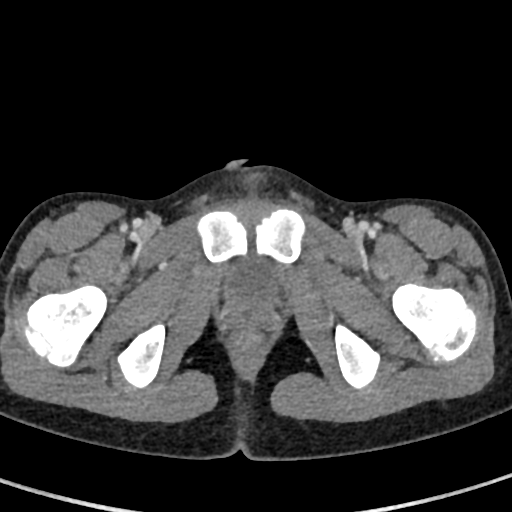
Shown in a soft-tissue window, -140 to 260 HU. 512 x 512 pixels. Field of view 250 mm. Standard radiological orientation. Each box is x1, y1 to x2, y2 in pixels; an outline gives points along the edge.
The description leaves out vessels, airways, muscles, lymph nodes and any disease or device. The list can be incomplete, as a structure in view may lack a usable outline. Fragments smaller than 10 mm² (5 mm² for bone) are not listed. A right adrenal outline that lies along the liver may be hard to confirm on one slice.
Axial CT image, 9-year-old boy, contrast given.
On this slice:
Urinary bladder at x1=225 y1=255 x2=275 y2=301; 4.7 cm². Rectum: x1=228 y1=332 x2=265 y2=368; 2.6 cm². The prostate is at x1=224 y1=301 x2=273 y2=330; 3.2 cm². Right proximal femur at outline [84, 285, 94, 285, 103, 290, 107, 298, 107, 309, 80, 348, 75, 361, 66, 367, 53, 365, 39, 355, 27, 339, 24, 329, 28, 323, 28, 309, 35, 300, 45, 294, 61, 294]; 11.2 cm². Left proximal femur: outline [406, 283, 453, 289, 460, 293, 472, 309, 476, 320, 475, 335, 469, 347, 460, 356, 444, 362, 434, 361, 428, 349, 397, 318, 392, 309, 392, 294, 398, 286]; 11.1 cm². Other bones at x1=118 y1=324 x2=164 y2=387; x1=198 y1=211 x2=246 y2=262; x1=256 y1=209 x2=304 y2=263; x1=335 y1=325 x2=379 y2=388. Skin surface: outline [232, 162, 281, 168, 348, 200, 424, 198, 455, 206, 471, 217, 487, 236, 510, 280, 510, 412, 399, 447, 302, 461, 260, 461, 242, 456, 193, 460, 140, 455, 74, 441, 1, 418, 0, 255, 1, 247, 22, 220, 39, 204, 61, 194, 103, 192, 153, 198].